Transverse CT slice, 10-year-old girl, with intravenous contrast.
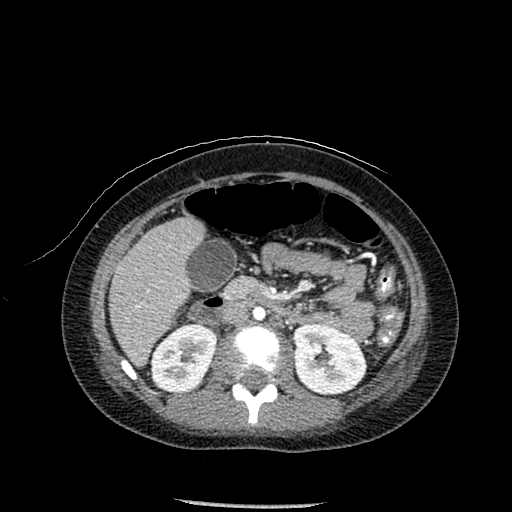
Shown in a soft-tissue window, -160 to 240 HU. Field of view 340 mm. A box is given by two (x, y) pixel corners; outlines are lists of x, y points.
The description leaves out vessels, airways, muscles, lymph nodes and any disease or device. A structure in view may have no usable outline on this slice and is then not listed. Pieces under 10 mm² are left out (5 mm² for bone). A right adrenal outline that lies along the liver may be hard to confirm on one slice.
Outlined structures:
| Structure | Location |
|---|---|
| Spinal canal | outline (253, 369) (261, 371) (267, 378) (265, 385) (261, 388) (247, 388) (243, 385) (241, 381) (242, 374) (248, 370) |
| Liver | outline (181, 217) (195, 219) (204, 228) (203, 237) (187, 251) (182, 263) (189, 295) (169, 328) (154, 342) (145, 364) (138, 366) (125, 353) (112, 324) (109, 310) (112, 279) (122, 258) (146, 233) |
| Gallbladder | outline (211, 239) (219, 239) (226, 242) (236, 256) (236, 264) (233, 273) (226, 282) (216, 289) (201, 291) (194, 289) (189, 284) (184, 272) (184, 264) (188, 254) (196, 245) |
| Pancreas | outline (239, 276) (248, 276) (254, 278) (257, 281) (258, 286) (254, 289) (241, 294) (230, 294) (224, 292) (223, 289) (225, 286) (234, 278) |
| Duodenum | outline (216, 294) (221, 295) (226, 301) (223, 312) (216, 321) (199, 322) (194, 321) (188, 317) (188, 310) (193, 304) (208, 296); outline (250, 292) (257, 292) (264, 297) (285, 306) (288, 312) (285, 315) (281, 315) (258, 301) (248, 299) (247, 295) |
| Small intestine | outline (271, 242) (297, 250) (323, 250) (343, 262) (363, 264) (366, 267) (364, 289) (360, 296) (372, 302) (375, 310) (372, 316) (373, 330) (364, 342) (359, 342) (347, 332) (328, 323) (298, 323) (291, 318) (290, 311) (293, 308) (307, 313) (333, 310) (334, 305) (326, 301) (324, 296) (337, 283) (329, 276) (305, 271) (266, 272) (261, 264) (260, 252) (265, 244) |
| Large intestine | outline (280, 180) (308, 182) (348, 198) (379, 226) (382, 241) (375, 247) (356, 245) (321, 219) (297, 222) (263, 237) (251, 237) (218, 231) (182, 205) (188, 194) (203, 188) (236, 182); outline (387, 262) (393, 263) (396, 267) (397, 273) (395, 290) (390, 298) (381, 301) (376, 296) (376, 280) (382, 266); outline (384, 306) (395, 306) (401, 309) (403, 312) (403, 319) (399, 331) (393, 343) (387, 348) (379, 347) (376, 341) (378, 328) (380, 324) (378, 311) (380, 308) |
| Right kidney | outline (188, 324) (198, 324) (213, 332) (216, 338) (215, 350) (201, 381) (194, 389) (185, 392) (168, 391) (158, 386) (152, 378) (152, 356) (158, 345) (169, 334) |
| Left kidney | outline (312, 323) (335, 328) (350, 336) (359, 346) (366, 368) (362, 378) (352, 388) (338, 393) (323, 394) (307, 387) (298, 377) (294, 359) (296, 348) (294, 332) (298, 327) |
| Bones | (121, 361)-(135, 378); outline (236, 384) (239, 384) (246, 389) (254, 397) (270, 384) (274, 386) (276, 389) (277, 395) (275, 398) (272, 401) (264, 402) (260, 405) (257, 413) (257, 420) (254, 423) (248, 421) (249, 411) (245, 402) (243, 400) (237, 400) (235, 398) (232, 388); outline (256, 326) (273, 333) (277, 339) (277, 351) (267, 355) (265, 358) (265, 360) (269, 364) (271, 363) (273, 365) (269, 371) (260, 365) (254, 363) (253, 361) (248, 362) (248, 357) (243, 351) (240, 350) (236, 341) (236, 337) (240, 332) (245, 329) |
| Skin surface | outline (252, 141) (304, 144) (338, 154) (364, 167) (415, 213) (447, 265) (459, 316) (451, 364) (431, 400) (406, 423) (382, 437) (351, 447) (303, 453) (172, 447) (134, 433) (109, 419) (88, 398) (70, 368) (60, 323) (62, 294) (74, 256) (95, 222) (127, 191) (163, 168) (215, 146) |